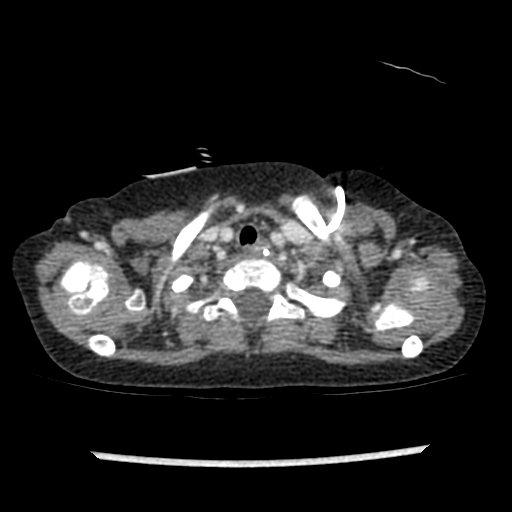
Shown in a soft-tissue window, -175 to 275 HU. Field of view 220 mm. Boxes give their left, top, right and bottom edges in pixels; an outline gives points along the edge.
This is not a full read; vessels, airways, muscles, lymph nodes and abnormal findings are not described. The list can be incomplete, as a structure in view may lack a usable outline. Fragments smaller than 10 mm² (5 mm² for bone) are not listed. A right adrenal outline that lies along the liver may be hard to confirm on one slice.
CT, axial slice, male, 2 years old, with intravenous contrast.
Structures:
Spinal canal: outline (248, 289) (259, 290) (265, 296) (266, 307) (265, 310) (259, 315) (254, 316) (246, 314) (239, 304) (239, 296)
Esophagus: left=252, top=240, right=274, bottom=256
Bones: outline (77, 262) (87, 263) (91, 266) (100, 266) (107, 274) (105, 282) (108, 291) (106, 295) (93, 305) (86, 313) (77, 313) (73, 310) (68, 302) (70, 298) (77, 293) (68, 291) (61, 283) (66, 272); left=89, top=335, right=114, bottom=355; left=125, top=290, right=145, bottom=310; outline (204, 212) (207, 212) (208, 215) (201, 229) (185, 250) (174, 261) (172, 260) (174, 242) (179, 233) (183, 228); left=172, top=274, right=192, bottom=292; left=187, top=300, right=207, bottom=312; left=203, top=297, right=236, bottom=320; outline (250, 260) (264, 260) (271, 263) (279, 272) (279, 281) (277, 285) (268, 291) (256, 285) (247, 285) (244, 288) (236, 291) (230, 289) (224, 283) (223, 279) (226, 272) (240, 262); outline (276, 294) (279, 294) (283, 297) (289, 304) (302, 309) (303, 317) (280, 317) (269, 320) (269, 311) (273, 304) (273, 297); outline (288, 284) (312, 295) (321, 298) (334, 298) (343, 302) (344, 304) (338, 312) (329, 317) (317, 316) (301, 301) (292, 298) (288, 295); outline (299, 197) (305, 197) (317, 209) (325, 224) (325, 229) (328, 234) (326, 240) (323, 240) (318, 237) (301, 220) (296, 213) (293, 207) (293, 203); left=323, top=271, right=340, bottom=287; outline (390, 304) (393, 304) (400, 309) (407, 311) (412, 316) (413, 319) (407, 325) (378, 329) (375, 323) (384, 311) (384, 309); left=402, top=335, right=422, bottom=357
Skin surface: outline (256, 161) (288, 162) (319, 171) (356, 169) (370, 172) (443, 218) (459, 237) (484, 289) (481, 323) (462, 358) (441, 373) (402, 383) (258, 390) (107, 385) (76, 377) (52, 360) (32, 327) (13, 275) (14, 256) (24, 241) (74, 205) (112, 193) (146, 176) (203, 163)